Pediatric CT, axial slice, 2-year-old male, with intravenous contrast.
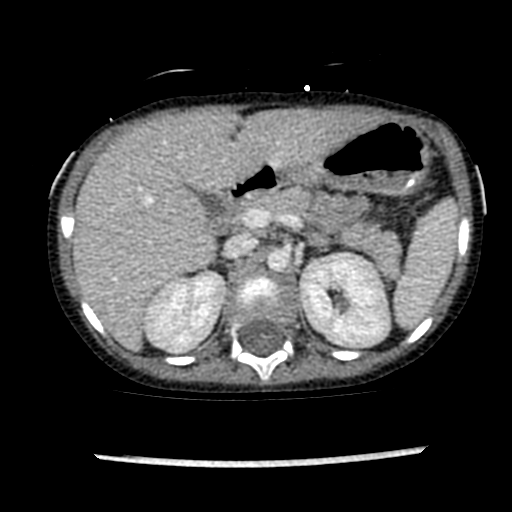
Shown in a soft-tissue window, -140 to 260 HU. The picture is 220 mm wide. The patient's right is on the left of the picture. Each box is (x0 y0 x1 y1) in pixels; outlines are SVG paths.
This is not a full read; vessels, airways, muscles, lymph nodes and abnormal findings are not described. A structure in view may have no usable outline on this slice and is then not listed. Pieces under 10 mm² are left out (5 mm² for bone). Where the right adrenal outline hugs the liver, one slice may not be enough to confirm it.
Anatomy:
| Label | Position |
|---|---|
| Liver | outline M273 108L347 110L387 118L298 165L279 168L263 159L223 189H207L182 181L181 186L191 193L207 216L205 231L216 240L215 255L202 267L167 277L149 293L140 313L142 345L137 351L125 347L86 299L74 268L76 200L92 168L116 139L154 120L218 112H236L246 117Z |
| Right kidney | outline M204 270L219 273L226 285L211 332L196 347L184 353L174 354L152 346L141 328L142 310L149 295L172 276L183 275L189 278Z |
| Gallbladder | outline M183 183L190 184L204 190L222 192L225 203V210L216 217L213 218L209 216L195 195L185 187L182 184Z |
| Duodenum | outline M264 160H267L280 172L281 184L279 188L273 193L258 196L244 211L232 233L218 236L208 233L207 228L209 222L217 219L227 210L225 192L237 179L253 170Z |
| Right adrenal gland | (212 259 225 267) |
| Spinal canal | (243 320 281 350) |
| Pancreas | (256 185 310 214); outline M360 221L371 222L377 225L382 232L391 230L397 234L401 242L402 253L399 261V275L395 281H388L383 277L372 257L341 243L340 235L344 227L347 224Z |
| Stomach | outline M387 120L417 126L431 143L433 155L425 180L412 195L344 191L301 182L282 184L283 170L311 162Z |
| Left kidney | outline M336 251H351L369 259L383 281L392 328L388 337L374 347L353 349L332 344L309 324L300 305L298 279L307 261Z |
| Small intestine | (306 190 370 245) |
| Spleen | outline M446 197L455 200L457 214L451 270L429 308L414 325L406 329L394 316V289L404 269L420 219Z |
| Bones | (61 216 74 237); (82 303 103 332); (167 356 194 365); outline M234 340L238 343L242 352L251 354L258 358H267L277 351L282 350L284 348V344L287 341L291 344L292 352L288 353L284 360L276 364L267 378L264 379L261 377L258 371L251 365L239 361L236 356H232Z; (241 276 276 302); (333 351 358 360); (408 318 431 341); (458 219 468 254) |
| Skin surface | outline M304 89L355 92L417 108L440 118L460 138L479 171L485 193L481 254L477 274L463 308L443 335L417 359L385 377L354 387L289 393H186L150 388L117 373L78 335L64 314L52 284L46 239L48 201L61 166L97 128L150 102L190 94Z |